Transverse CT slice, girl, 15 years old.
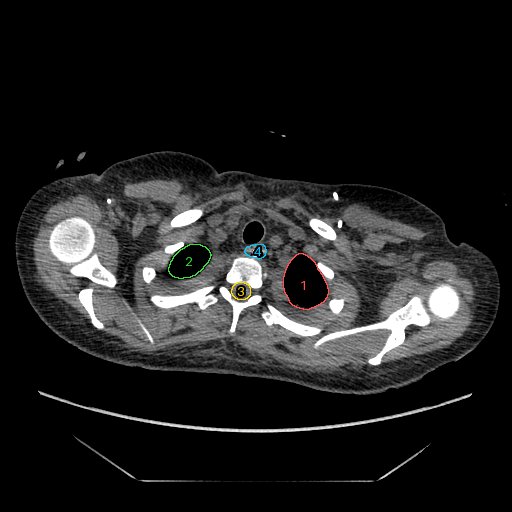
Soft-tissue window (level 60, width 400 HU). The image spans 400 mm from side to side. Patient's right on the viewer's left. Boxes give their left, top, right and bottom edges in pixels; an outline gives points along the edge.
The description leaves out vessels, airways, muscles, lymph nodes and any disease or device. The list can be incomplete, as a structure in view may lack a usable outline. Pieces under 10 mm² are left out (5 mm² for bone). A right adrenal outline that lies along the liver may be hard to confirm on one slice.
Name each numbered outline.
1: left lung
2: right lung
3: spinal canal
4: esophagus
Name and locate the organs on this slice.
[{"structure": "right lung", "location": ["left=168, top=244, right=211, bottom=278"]},
{"structure": "spinal canal", "location": ["left=231, top=281, right=250, bottom=299"]},
{"structure": "esophagus", "location": ["left=244, top=244, right=266, bottom=258"]},
{"structure": "left lung", "location": ["left=283, top=253, right=328, bottom=309"]},
{"structure": "bones", "location": ["outline (71, 218) (81, 218) (91, 228) (94, 236) (93, 246) (85, 258) (87, 260) (95, 255) (100, 264) (115, 279) (113, 286) (96, 283) (85, 276) (75, 275) (71, 270) (76, 264) (74, 262) (63, 261) (52, 252) (50, 247) (52, 232) (58, 225)", "outline (86, 289) (91, 290) (91, 303) (93, 312) (96, 318) (102, 324) (101, 327) (97, 327) (92, 322) (90, 315) (79, 299) (80, 292)", "left=142, top=268, right=155, bottom=281", "outline (205, 287) (211, 288) (208, 294) (212, 296) (215, 299) (215, 301) (204, 308) (201, 308) (194, 301) (190, 301) (173, 307) (161, 307) (154, 303) (152, 300) (154, 296) (181, 296)", "left=165, top=242, right=182, bottom=253", "left=171, top=210, right=201, bottom=227", "outline (221, 288) (225, 288) (229, 292) (231, 298) (236, 302) (246, 302) (253, 296) (259, 296) (260, 298) (257, 303) (247, 306) (240, 311) (237, 316) (235, 328) (232, 331) (231, 327) (234, 318) (233, 307) (231, 303) (222, 295) (220, 291)", "left=227, top=258, right=261, bottom=287", "outline (270, 307) (276, 309) (282, 315) (294, 322) (316, 328) (318, 332) (313, 335) (300, 335) (285, 328) (278, 323) (273, 323) (269, 325) (263, 317) (263, 315) (269, 311)", "outline (313, 219) (320, 220) (327, 224) (334, 231) (335, 237) (333, 239) (328, 239) (315, 231) (310, 225) (310, 222)", "outline (414, 297) (417, 297) (420, 300) (429, 317) (429, 321) (425, 325) (418, 325) (414, 323) (408, 324) (404, 328) (403, 341) (399, 345) (387, 351) (378, 363) (374, 364) (369, 361) (384, 347) (391, 333) (391, 331) (387, 328) (382, 327) (376, 329) (365, 329) (328, 339) (317, 344) (319, 340) (329, 334) (383, 322)", "left=318, top=264, right=333, bottom=278", "left=330, top=299, right=343, bottom=313", "left=429, top=286, right=458, bottom=317"]},
{"structure": "skin surface", "location": ["outline (156, 152) (189, 154) (226, 172) (239, 171) (318, 184) (363, 184) (409, 196) (440, 218) (453, 241) (476, 248) (493, 264) (499, 282) (499, 299) (491, 326) (481, 341) (462, 357) (401, 387) (360, 395) (323, 391) (264, 377) (148, 369) (115, 363) (83, 351) (56, 334) (40, 318) (26, 296) (16, 260) (16, 232) (20, 217) (32, 196) (56, 178) (95, 174) (118, 162)"]}]